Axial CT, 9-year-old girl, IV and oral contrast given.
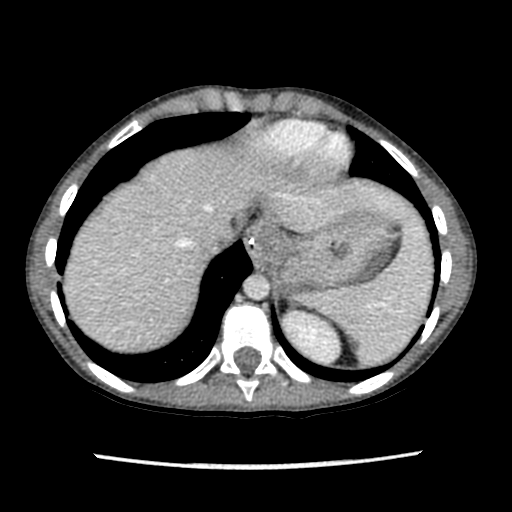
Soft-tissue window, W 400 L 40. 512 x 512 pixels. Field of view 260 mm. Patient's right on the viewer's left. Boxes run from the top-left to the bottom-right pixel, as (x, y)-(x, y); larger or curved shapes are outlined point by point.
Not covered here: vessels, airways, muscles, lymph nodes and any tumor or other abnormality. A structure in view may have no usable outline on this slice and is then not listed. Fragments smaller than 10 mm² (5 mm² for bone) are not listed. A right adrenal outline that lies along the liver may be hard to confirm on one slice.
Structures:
[{"structure": "vertebral canal", "location": ["(233, 347)-(259, 370)"]},
{"structure": "right lung", "location": ["outline (206, 112) (238, 112) (247, 115) (248, 119) (241, 127) (218, 139) (166, 151) (144, 163) (129, 179) (117, 183) (101, 197) (77, 229) (60, 272) (56, 266) (56, 251) (64, 219) (79, 189) (100, 159) (157, 120)", "outline (238, 241) (251, 262) (251, 271) (223, 312) (208, 354) (183, 375) (164, 381) (126, 379) (95, 362) (73, 335) (71, 322) (90, 340) (120, 355) (146, 354) (169, 345) (192, 320) (208, 266)"]},
{"structure": "left lung", "location": ["outline (274, 313) (286, 340) (298, 353) (311, 362) (329, 368) (344, 370) (361, 370) (379, 366) (386, 367) (378, 373) (358, 381) (331, 381) (316, 377) (297, 366) (286, 354) (274, 333)", "outline (349, 126) (378, 143) (411, 176) (418, 187) (431, 212) (437, 232) (440, 260) (438, 278) (435, 284) (436, 268) (432, 243) (425, 221) (414, 205) (401, 194) (389, 193) (383, 184) (351, 173) (350, 167) (355, 150) (348, 132)"]},
{"structure": "heart", "location": ["outline (274, 116) (313, 118) (342, 126) (353, 146) (347, 170) (340, 176) (324, 178) (308, 173) (296, 164) (283, 166) (262, 157) (250, 139) (250, 131) (258, 120)"]},
{"structure": "esophagus", "location": ["(244, 221)-(273, 267)"]},
{"structure": "liver", "location": ["outline (207, 147) (230, 148) (264, 174) (295, 186) (374, 185) (403, 199) (414, 212) (395, 222) (381, 213) (357, 209) (309, 231) (297, 232) (255, 200) (241, 210) (230, 235) (201, 266) (189, 309) (168, 340) (141, 351) (118, 350) (100, 343) (78, 325) (65, 296) (66, 269) (80, 230) (119, 190) (138, 180) (154, 162) (181, 150)"]},
{"structure": "spleen", "location": ["outline (412, 215) (420, 218) (429, 241) (432, 281) (427, 302) (415, 328) (398, 351) (380, 361) (361, 365) (354, 338) (333, 319) (294, 297) (305, 292) (358, 286) (375, 279) (399, 253) (403, 242) (402, 223)"]},
{"structure": "stomach", "location": ["outline (358, 213) (374, 214) (386, 219) (390, 235) (383, 247) (355, 276) (339, 283) (323, 285) (293, 285) (284, 281) (281, 275) (282, 259) (293, 238) (321, 232)"]},
{"structure": "left kidney", "location": ["(282, 311)-(339, 362)"]},
{"structure": "bone", "location": ["(45, 238)-(56, 265)", "(51, 292)-(64, 325)", "(59, 185)-(76, 215)", "outline (89, 363) (94, 364) (109, 372) (129, 386) (132, 390) (122, 391) (101, 380) (90, 369) (88, 366)", "(109, 121)-(140, 147)", "outline (213, 348) (215, 348) (219, 352) (219, 359) (199, 379) (188, 384) (179, 385) (177, 381) (197, 368) (210, 355)", "(221, 305)-(275, 374)", "(237, 380)-(258, 400)", "outline (278, 347) (281, 348) (288, 359) (308, 377) (308, 381) (304, 382) (293, 378) (274, 359) (274, 352)", "outline (387, 372) (392, 373) (391, 377) (385, 383) (375, 389) (364, 393) (352, 393) (350, 391) (351, 388) (361, 382)", "outline (381, 140) (387, 142) (398, 150) (411, 163) (417, 174) (412, 174) (399, 163) (381, 143)", "(421, 307)-(439, 342)", "(432, 206)-(446, 233)", "(441, 251)-(451, 282)"]},
{"structure": "body surface (skin)", "location": ["outline (202, 85) (299, 87) (340, 98) (409, 146) (449, 189) (473, 235) (475, 280) (467, 304) (451, 331) (406, 379) (361, 401) (323, 409) (291, 412) (192, 411) (147, 405) (114, 395) (81, 377) (58, 352) (32, 308) (25, 278) (28, 244) (46, 201) (73, 163) (128, 114) (169, 92)"]}]